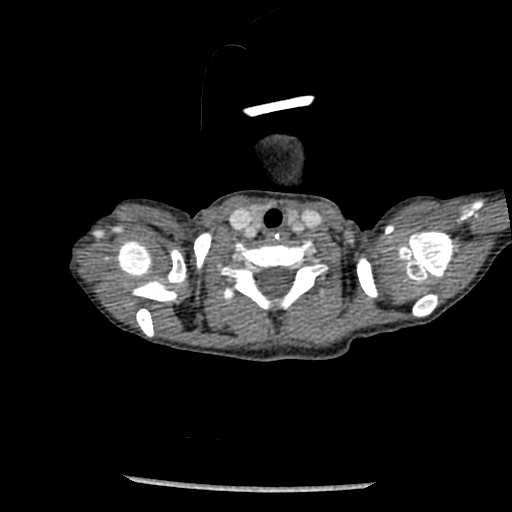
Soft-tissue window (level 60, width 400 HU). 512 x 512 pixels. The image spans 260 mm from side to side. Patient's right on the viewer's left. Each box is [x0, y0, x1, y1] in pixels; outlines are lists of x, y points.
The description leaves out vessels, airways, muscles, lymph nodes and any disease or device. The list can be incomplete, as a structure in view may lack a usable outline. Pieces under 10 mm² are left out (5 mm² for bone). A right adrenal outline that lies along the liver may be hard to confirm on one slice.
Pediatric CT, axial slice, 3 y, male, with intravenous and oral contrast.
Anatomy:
Spinal canal at [254, 267, 293, 299]. Esophagus at [265, 229, 288, 241]. The bones are at [118, 242, 150, 275]; [134, 282, 176, 300]; [136, 309, 153, 336]; [168, 250, 185, 282]; [194, 234, 210, 266]; outline 226,268 237,270 243,269 250,272 252,275 252,282 258,292 267,302 267,306 265,308 261,307 249,296 238,290 236,287 238,279 234,276 230,276 226,273 223,273 223,270; [224, 290, 230, 299]; outline 307,242 310,242 311,244 304,250 300,260 291,265 277,264 260,266 249,261 244,256 240,257 237,251 237,247 240,245 248,250 259,249 264,246 284,246 288,248 301,248; outline 316,265 324,265 327,267 323,275 318,274 314,278 313,285 310,288 300,294 287,307 284,306 283,302 294,285 296,274 298,271 303,267 313,267; [357, 259, 376, 296]; [400, 232, 452, 281]; [413, 294, 437, 315]. Skin surface: outline 268,134 285,134 301,142 307,152 315,189 359,224 373,223 408,198 450,197 490,191 498,194 510,210 510,245 467,294 436,318 421,325 364,338 328,359 253,361 186,351 143,339 107,319 72,273 72,252 84,233 128,200 155,200 193,211 250,187 255,181 252,148.